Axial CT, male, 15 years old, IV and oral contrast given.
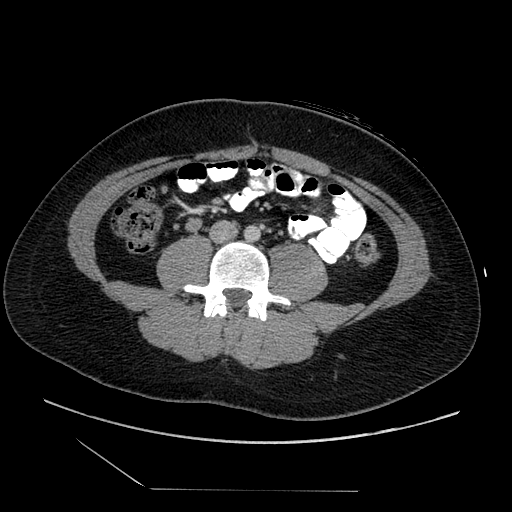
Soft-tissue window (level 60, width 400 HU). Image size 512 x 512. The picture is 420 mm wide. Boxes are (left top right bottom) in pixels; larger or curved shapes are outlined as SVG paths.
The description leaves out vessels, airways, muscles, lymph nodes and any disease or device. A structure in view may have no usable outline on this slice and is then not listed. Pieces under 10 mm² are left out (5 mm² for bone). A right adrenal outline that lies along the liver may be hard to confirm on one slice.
On this slice:
- Large intestine: outline M142 184H149L153 187L156 194L155 201L165 209V216L155 249L146 254L133 255L129 253L125 241L116 237L111 231L109 218L118 200L130 188Z; (353 232 380 266)
- Small intestine: (176 160 238 193); outline M249 157H264L320 180L340 184L361 203L365 211V226L338 261L331 265L324 263L307 244L287 234L290 213L314 214L329 222L333 212L329 198L289 197L269 192L258 197L243 211H235L224 203L221 198L223 194L248 185L244 162Z
- Bones: outline M236 242L248 244L264 256L268 268V291L272 295L281 296L289 301V304L269 301L265 307L266 318L264 320L249 314L247 301L252 293L248 289L224 288L222 293L225 296L226 313L222 316L218 313L206 316L204 315L205 296L184 288L188 284L206 286L210 281L212 260L217 252L226 245Z
- Skin surface: outline M206 98L305 103L347 114L385 136L422 169L457 222L477 275L479 328L469 354L460 365L436 383L387 407L346 419L312 423L275 419L212 403L149 399L106 387L41 355L18 336L8 318L1 282L12 248L42 199L76 161L115 130L159 108Z